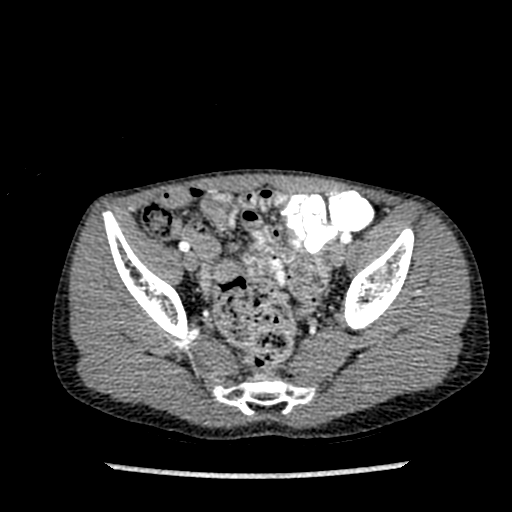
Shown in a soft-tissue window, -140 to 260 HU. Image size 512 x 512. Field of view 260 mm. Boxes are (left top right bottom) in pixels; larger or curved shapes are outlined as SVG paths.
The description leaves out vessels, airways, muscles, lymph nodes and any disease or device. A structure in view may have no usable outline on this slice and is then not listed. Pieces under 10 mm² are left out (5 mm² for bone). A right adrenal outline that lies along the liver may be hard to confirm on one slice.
Transverse CT slice, boy aged 8, with intravenous and oral contrast.
Structures:
The large intestine is at (131 200 178 241); outline M233 260L261 265L282 289L293 310L295 337L291 350L282 364L267 374L256 373L241 361L214 319V276L222 264Z; (286 257 327 304). Small intestine at outline M190 185L224 190H251L264 185L314 193L354 189L371 204L373 219L365 229L340 233L319 250L292 259L278 271L244 254L208 262L186 236L182 213L161 198L165 192Z. Bones at outline M107 211L113 215L136 257L148 270L176 292L186 318L187 328L183 335L178 337L171 334L155 322L125 285L118 273L106 233L103 214Z; outline M265 380H278L293 387L305 389L312 388L313 394L309 401L293 405L287 413L283 412L289 403L286 400L270 404L247 400L245 404L253 412L249 415L245 414L237 406L221 402L214 394L216 386H221L224 389L234 387L235 389L245 382L253 383Z; outline M406 228L410 229L413 234V245L410 262L399 292L373 321L362 328L351 327L346 321L344 312L345 299L352 280L382 255Z. Skin surface: outline M247 167L305 170L337 176L415 194L438 206L467 240L483 285L489 352L478 376L441 403L407 421L364 433L324 439H199L113 417L69 394L60 382L53 362L52 312L66 252L85 210L98 197L115 190L209 171Z.